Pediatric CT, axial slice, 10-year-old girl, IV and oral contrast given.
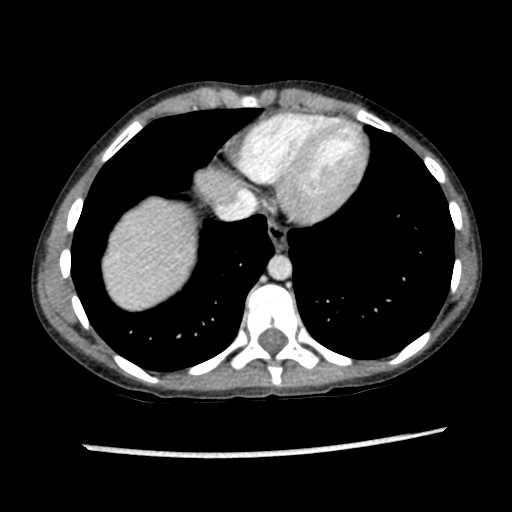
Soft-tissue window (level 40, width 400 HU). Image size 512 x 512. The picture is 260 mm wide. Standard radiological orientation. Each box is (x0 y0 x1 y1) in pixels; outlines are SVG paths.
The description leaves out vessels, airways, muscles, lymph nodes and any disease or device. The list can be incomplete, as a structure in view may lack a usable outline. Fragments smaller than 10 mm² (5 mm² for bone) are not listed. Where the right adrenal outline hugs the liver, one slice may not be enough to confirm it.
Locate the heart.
Outline M280 112L349 118L362 126L368 141L369 156L357 187L335 212L312 225L290 221L273 187L245 178L225 152L230 140L242 129L259 118Z; area 29.3 cm².
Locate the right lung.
Outline M242 108H255L259 112L229 136L206 163L191 172L186 187L168 195L146 193L119 215L105 238L99 257L103 290L118 309L140 314L166 303L189 283L198 267L207 222H237L256 215L265 219L273 254L245 295L241 319L229 344L193 365L169 371L143 367L121 355L100 335L78 295L72 277V243L84 202L103 166L155 120L190 112Z; area 64.7 cm².
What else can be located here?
Liver: outline M148 196L182 197L193 205L199 218L197 255L190 276L178 291L151 308L129 311L110 298L102 276L101 261L108 237L119 219Z; (192 167 239 203); area 26.1 cm²
Vertebral canal: (259 328 285 353)
Esophagus: (268 221 285 244)
Left lung: outline M368 127L398 138L421 160L437 182L453 225V265L447 293L428 328L393 353L361 359L328 348L306 327L294 291V266L290 258L288 233L327 220L358 190L372 153Z; area 64.9 cm²
Bone: (60 250 70 277); (67 200 81 229); (72 296 87 327); outline M134 122H137L140 125V129L110 157L105 159L104 154L108 148Z; outline M118 356L134 364L151 378H154L156 381H147L127 372L121 368L117 363L116 357Z; outline M267 285L278 286L290 295L294 313L298 318L294 337L303 349L317 359L316 363L309 368L289 357L281 359L277 357L288 343V337L274 325L272 317L269 326L257 337V343L268 355L266 358L256 357L239 368L234 367L232 362L247 347L248 344L245 343L231 349L205 373H192V368L229 348L241 332L244 333L247 342H250L251 336L247 321L251 310L248 305L249 298L257 289Z; (242 97 255 105); (269 367 281 384); outline M302 329L307 338L336 354L346 357L349 360V362L346 365L332 363L311 343L308 341H300L298 339V335Z; (358 110 389 130); outline M424 334H427L428 336L427 341L416 352L397 363L391 362L409 344Z; (425 158 444 181); (450 202 461 228); (451 261 461 290)
Body surface (skin): outline M282 80L324 82L360 94L405 121L443 156L467 196L480 239L481 280L466 317L442 346L408 371L380 383L316 397L214 402L165 398L119 387L92 373L49 336L32 299L35 249L46 219L68 178L111 126L137 104L162 90L191 82L262 84Z